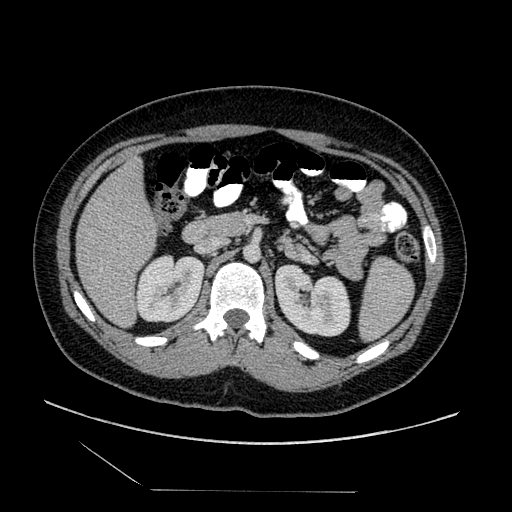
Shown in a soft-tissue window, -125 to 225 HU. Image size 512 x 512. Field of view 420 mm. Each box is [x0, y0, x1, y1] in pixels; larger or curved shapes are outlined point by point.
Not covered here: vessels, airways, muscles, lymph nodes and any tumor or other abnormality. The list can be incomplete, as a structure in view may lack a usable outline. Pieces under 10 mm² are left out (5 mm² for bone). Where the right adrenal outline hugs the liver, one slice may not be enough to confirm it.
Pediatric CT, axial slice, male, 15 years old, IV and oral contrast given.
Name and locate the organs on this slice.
| Label | Position |
|---|---|
| Liver | outline 136,155 142,161 145,199 159,227 153,252 135,274 133,323 122,328 108,319 86,292 76,261 76,236 82,213 96,189 114,170 |
| Right kidney | outline 163,255 168,255 174,264 181,258 192,257 199,260 204,266 195,303 184,315 168,322 151,321 142,317 136,300 136,291 142,272 151,262 |
| Large intestine | [154, 148, 187, 238]; [394, 231, 420, 264] |
| Duodenum | [182, 219, 209, 243]; outline 282,237 286,237 291,240 297,253 297,259 288,257 284,253 284,246 279,241 279,239 |
| Small intestine | outline 272,140 312,148 327,164 337,159 359,161 369,171 370,180 380,178 384,182 383,199 397,202 405,209 407,218 403,227 390,233 383,245 369,249 362,280 347,278 333,264 321,258 334,242 331,235 322,245 306,230 296,230 287,223 284,210 279,205 282,194 268,179 252,175 237,201 225,209 211,207 212,193 209,190 190,197 182,189 182,180 189,166 188,148 192,144 209,142 224,155 249,156; outline 296,243 306,247 316,257 318,263 308,264 302,262 299,258 300,255 296,247 |
| Pancreas | [206, 212, 244, 234] |
| Spinal canal | [226, 309, 247, 327] |
| Left kidney | outline 287,264 299,267 314,282 324,276 332,276 343,284 349,303 349,321 341,332 330,336 308,333 288,319 280,306 275,284 277,269 |
| Spleen | outline 379,256 390,258 405,268 413,279 414,291 407,309 399,320 379,337 371,341 364,341 359,332 360,309 372,262 |
| Skeleton | outline 75,292 77,292 87,304 94,317 93,320 91,320 76,303 74,296; [136, 337, 166, 346]; outline 232,263 240,263 251,268 261,281 262,315 265,324 261,341 250,337 251,332 245,326 250,317 242,308 233,307 224,313 222,317 227,325 222,330 222,334 218,334 213,340 205,328 196,329 194,327 204,320 209,313 212,286 216,275 224,266; outline 295,342 301,342 314,351 318,356 316,358 309,358 302,355 294,347; outline 386,341 386,348 377,356 362,362 359,362 357,360 361,354 370,348; [424, 227, 436, 261] |
| Outer skin contour | outline 246,85 320,92 354,102 389,118 407,131 430,156 447,185 461,221 467,253 465,285 457,315 445,341 429,363 404,386 340,415 317,419 272,419 240,411 215,413 141,399 79,369 54,340 38,299 32,266 36,220 50,183 68,157 93,133 133,108 183,92 |